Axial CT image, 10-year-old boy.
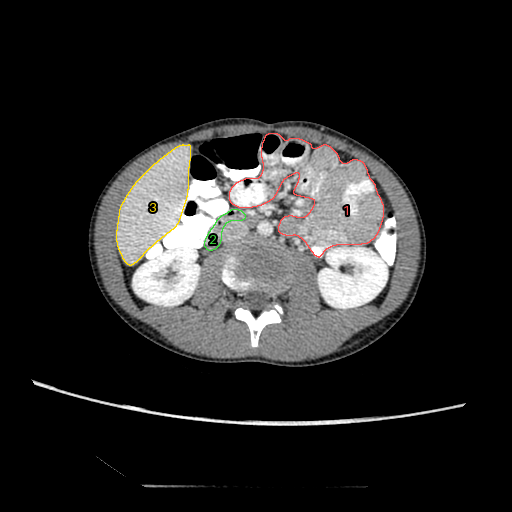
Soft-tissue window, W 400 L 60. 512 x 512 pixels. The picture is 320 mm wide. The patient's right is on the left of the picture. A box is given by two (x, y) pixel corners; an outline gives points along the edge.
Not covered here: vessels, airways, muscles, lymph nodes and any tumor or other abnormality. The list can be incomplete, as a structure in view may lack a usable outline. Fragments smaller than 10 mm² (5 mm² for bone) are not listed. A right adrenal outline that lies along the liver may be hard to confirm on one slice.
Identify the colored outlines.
1: small bowel
2: duodenum
3: liver
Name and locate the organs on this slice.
Liver: outline (182, 144) (190, 145) (190, 160) (187, 196) (179, 221) (136, 262) (129, 265) (122, 258) (116, 241) (120, 206) (135, 182) (160, 158); area 21.0 cm². Right kidney: outline (181, 246) (191, 247) (198, 253) (196, 262) (200, 270) (193, 293) (181, 303) (167, 306) (157, 305) (137, 296) (131, 286) (135, 271) (163, 252); area 12.1 cm². Large bowel at outline (247, 132) (263, 132) (259, 147) (260, 171) (257, 175) (234, 181) (224, 175) (221, 177) (219, 184) (230, 206) (207, 230) (202, 246) (199, 248) (181, 244) (144, 259) (153, 247) (180, 224) (189, 196) (191, 160) (196, 146) (208, 138); outline (390, 212) (395, 218) (397, 230) (396, 251) (394, 262) (392, 265) (386, 261) (373, 243) (382, 231) (388, 213); area 24.9 cm². Duodenum at outline (231, 209) (241, 210) (245, 214) (245, 218) (242, 220) (231, 220) (227, 222) (222, 229) (221, 240) (219, 245) (212, 250) (206, 249) (204, 246) (204, 241) (208, 232) (216, 220) (221, 215); area 2.6 cm². Small bowel at outline (268, 133) (277, 133) (285, 140) (299, 138) (313, 148) (326, 144) (343, 163) (352, 159) (362, 161) (383, 204) (383, 217) (375, 237) (367, 243) (333, 245) (318, 257) (297, 235) (280, 233) (278, 225) (284, 216) (303, 217) (314, 204) (313, 199) (293, 193) (299, 177) (297, 172) (285, 178) (274, 197) (261, 205) (238, 207) (232, 204) (229, 200) (231, 187) (240, 180) (257, 178) (261, 174) (261, 147); area 40.4 cm². Left kidney at outline (352, 246) (364, 246) (374, 251) (387, 265) (388, 278) (380, 291) (368, 302) (354, 307) (335, 308) (324, 300) (318, 284) (318, 274) (323, 268) (331, 267) (325, 258) (330, 249); area 13.6 cm². The bone is at (222, 266)-(236, 287); outline (276, 305) (278, 305) (282, 309) (282, 312) (279, 315) (281, 320) (278, 323) (267, 324) (259, 334) (257, 345) (253, 347) (251, 344) (249, 328) (244, 321) (238, 319) (235, 316) (235, 311) (238, 308) (242, 308) (249, 311) (254, 319) (257, 319) (263, 312) (272, 309) (274, 310) (274, 306). Body surface (skin) at outline (228, 118) (263, 123) (298, 120) (321, 124) (372, 151) (409, 190) (425, 235) (423, 274) (405, 312) (369, 345) (345, 357) (307, 367) (250, 361) (198, 361) (177, 355) (146, 338) (130, 326) (104, 297) (92, 270) (88, 233) (92, 212) (107, 183) (124, 164) (153, 144) (195, 126).